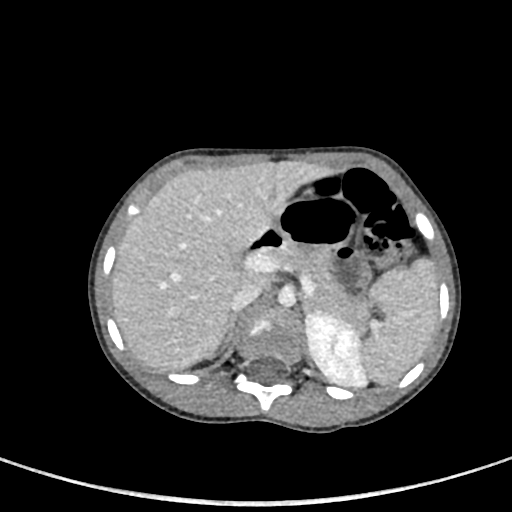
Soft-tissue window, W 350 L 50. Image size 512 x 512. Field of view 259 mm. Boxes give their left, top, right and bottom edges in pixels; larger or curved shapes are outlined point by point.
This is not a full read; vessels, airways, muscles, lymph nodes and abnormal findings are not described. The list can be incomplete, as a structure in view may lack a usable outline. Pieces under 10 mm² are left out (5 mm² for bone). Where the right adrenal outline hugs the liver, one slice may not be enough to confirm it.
Transverse CT slice, 5-year-old female, with contrast.
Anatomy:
- Spinal canal: outline (260, 356) (272, 356) (284, 361) (288, 368) (288, 374) (286, 379) (281, 383) (277, 384) (263, 384) (248, 378) (246, 375) (246, 366) (248, 362)
- Liver: outline (283, 160) (314, 163) (340, 171) (298, 185) (283, 200) (271, 221) (248, 243) (242, 268) (249, 272) (275, 272) (275, 275) (266, 289) (250, 284) (234, 293) (223, 325) (204, 358) (178, 371) (148, 369) (126, 345) (111, 302) (116, 254) (129, 225) (156, 190) (180, 172)
- Spleen: outline (419, 258) (431, 259) (436, 268) (438, 299) (433, 332) (417, 362) (393, 384) (381, 385) (372, 380) (362, 357) (363, 341) (380, 327) (383, 319) (368, 291) (388, 270) (408, 269)
- Stomach: outline (304, 196) (338, 196) (346, 200) (357, 214) (357, 223) (350, 237) (340, 244) (331, 246) (305, 245) (286, 240) (278, 231) (275, 222) (276, 215) (287, 201)
- Pancreas: outline (285, 245) (324, 247) (328, 251) (326, 268) (331, 282) (345, 296) (366, 308) (369, 312) (368, 328) (365, 333) (359, 332) (337, 314) (322, 308) (316, 299) (314, 287) (308, 275) (303, 270) (283, 263) (276, 258) (275, 254)
- Duodenum: outline (272, 224) (275, 226) (277, 232) (285, 241) (285, 243) (275, 250) (264, 249) (255, 252) (250, 251) (248, 249) (249, 245)
- Small intestine: outline (345, 244) (354, 248) (364, 258) (371, 269) (372, 275) (366, 286) (366, 292) (372, 304) (371, 307) (367, 307) (347, 295) (332, 281) (330, 277) (328, 269) (330, 255) (339, 246)
- Large intestine: outline (356, 166) (369, 168) (379, 174) (405, 206) (418, 234) (418, 252) (410, 262) (377, 272) (354, 245) (359, 222) (355, 206) (341, 195) (301, 192) (307, 182) (340, 174)
- Right adrenal gland: outline (232, 311) (236, 312) (236, 321) (233, 333) (226, 348) (216, 358) (207, 360) (206, 358) (210, 350) (222, 332) (228, 317)
- Left adrenal gland: left=298, top=293, right=315, bottom=314
- Left kidney: outline (319, 309) (339, 318) (358, 334) (361, 363) (368, 379) (366, 387) (353, 388) (337, 385) (329, 380) (314, 362) (308, 345) (304, 321) (310, 313)
- Skeleton: left=104, top=249, right=114, bottom=271; left=108, top=321, right=122, bottom=347; left=171, top=374, right=197, bottom=383; outline (241, 375) (248, 381) (254, 382) (265, 387) (283, 384) (288, 386) (290, 388) (290, 391) (286, 394) (279, 395) (274, 398) (269, 406) (265, 409) (262, 407) (260, 401) (253, 394) (243, 391) (238, 387) (237, 379); left=328, top=387, right=350, bottom=399; left=401, top=364, right=422, bottom=386; left=416, top=214, right=433, bottom=237; left=440, top=286, right=447, bottom=315
- Outer skin contour: outline (313, 146) (355, 146) (387, 156) (409, 176) (443, 224) (455, 253) (461, 290) (457, 329) (444, 363) (422, 390) (395, 411) (371, 423) (336, 431) (306, 432) (258, 421) (205, 423) (176, 416) (156, 406) (115, 370) (100, 346) (92, 323) (88, 270) (96, 239) (111, 210) (144, 171) (175, 152) (209, 147)